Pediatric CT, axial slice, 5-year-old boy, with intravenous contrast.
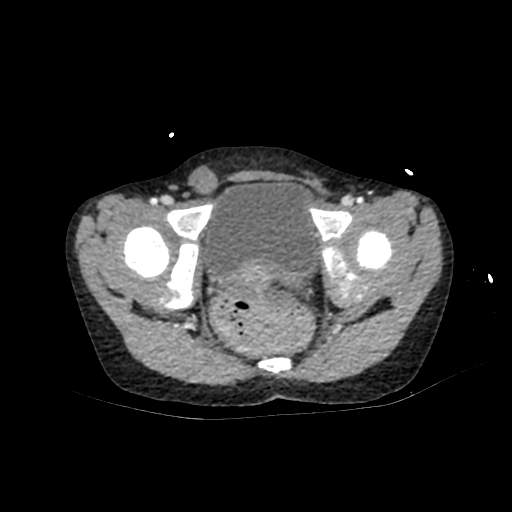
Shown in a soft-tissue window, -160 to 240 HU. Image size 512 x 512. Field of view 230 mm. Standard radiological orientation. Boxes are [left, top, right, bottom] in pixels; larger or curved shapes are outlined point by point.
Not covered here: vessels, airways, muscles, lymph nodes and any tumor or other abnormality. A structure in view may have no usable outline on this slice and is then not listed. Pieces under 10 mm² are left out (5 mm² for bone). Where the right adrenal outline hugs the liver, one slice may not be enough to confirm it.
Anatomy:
Right femoral head at outline 138,227 146,227 155,230 161,237 167,251 167,262 163,269 155,275 145,276 130,267 126,262 124,253 126,238 130,231. Gonad (testis) at outline 196,168 206,168 214,173 217,181 212,190 208,192 197,192 188,184 188,177 190,173. Urinary bladder: outline 272,182 296,183 310,192 308,214 316,252 311,271 305,275 293,275 266,261 254,261 230,275 217,276 209,272 205,263 206,242 218,197 234,186. The rectum is at outline 241,283 273,286 299,300 315,317 315,332 308,345 295,353 278,355 247,355 228,348 210,324 209,309 221,291. Left femoral head: outline 369,232 378,232 383,234 387,238 390,248 390,256 388,260 384,264 373,268 369,268 362,265 358,259 360,241 362,237. Other bones at outline 185,243 191,243 197,246 197,257 190,289 192,299 190,303 185,307 171,308 167,307 166,304 174,297 178,298 180,295 176,290 172,290 167,284 171,280 172,270 179,257 180,247; outline 204,205 211,205 209,217 195,239 191,239 178,234 167,219 168,214 173,210 181,210; [258, 358, 290, 372]; outline 312,208 324,211 347,212 351,216 351,221 340,234 339,237 333,236 329,239 324,240 322,239 322,235 313,220 312,213 310,211; [323, 247, 341, 272]; [336, 261, 345, 271]; [346, 273, 355, 280]. Skin surface: outline 228,146 270,146 292,150 344,172 413,190 438,208 452,244 451,284 427,355 415,376 404,387 362,403 324,405 280,401 248,407 211,408 142,397 123,389 107,374 86,329 68,272 65,244 73,215 83,203 102,192 158,176 196,154.